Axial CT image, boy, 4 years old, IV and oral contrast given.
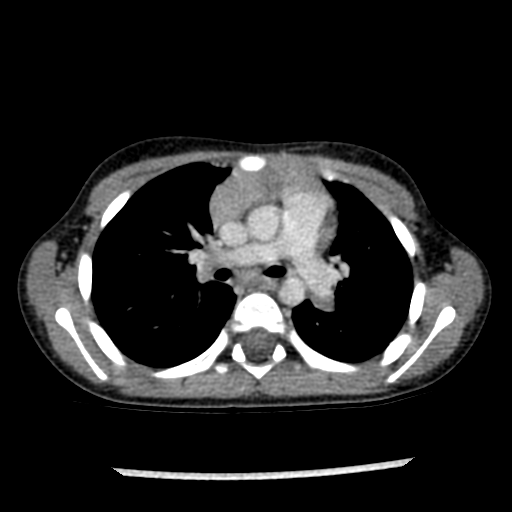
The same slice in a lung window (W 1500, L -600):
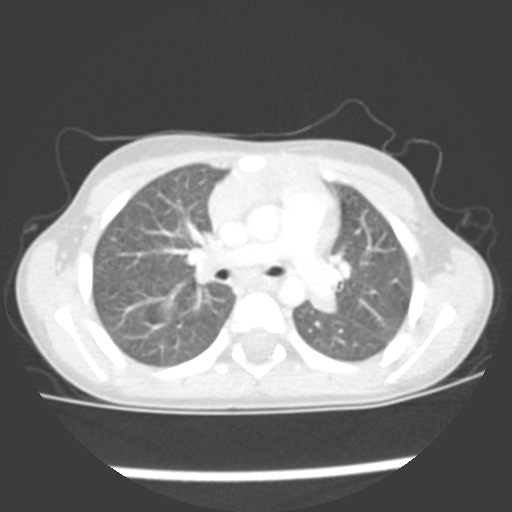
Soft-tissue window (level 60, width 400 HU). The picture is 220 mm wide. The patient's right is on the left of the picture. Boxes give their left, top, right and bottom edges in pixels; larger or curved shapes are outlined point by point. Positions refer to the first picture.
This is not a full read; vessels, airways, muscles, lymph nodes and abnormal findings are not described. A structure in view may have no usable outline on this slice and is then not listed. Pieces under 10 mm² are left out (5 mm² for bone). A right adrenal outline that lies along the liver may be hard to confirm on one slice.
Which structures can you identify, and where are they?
Right lung: outline (194, 163) (225, 169) (227, 174) (215, 185) (207, 202) (211, 231) (200, 233) (189, 227) (198, 245) (185, 252) (186, 261) (193, 267) (199, 284) (212, 281) (219, 270) (227, 270) (229, 274) (223, 282) (230, 287) (235, 301) (215, 339) (199, 354) (175, 365) (147, 365) (125, 354) (98, 317) (92, 298) (94, 250) (107, 225) (138, 190) (170, 170)
Thymus: outline (257, 171) (276, 171) (284, 183) (284, 193) (274, 199) (250, 204) (239, 218) (226, 219) (214, 231) (209, 206) (212, 193) (230, 175) (240, 176) (247, 172)
Spinal canal: left=244, top=327, right=273, bottom=360
Esophagus: left=245, top=277, right=278, bottom=293
Left lung: outline (339, 184) (355, 189) (386, 220) (405, 253) (411, 271) (411, 295) (401, 325) (380, 351) (359, 361) (335, 359) (315, 349) (299, 334) (292, 317) (294, 309) (305, 301) (322, 312) (334, 312) (338, 287) (351, 275) (352, 269) (342, 253) (331, 252) (340, 228) (339, 201) (334, 188)
Bones: outline (61, 307) (64, 307) (69, 312) (73, 326) (82, 345) (96, 365) (105, 374) (105, 379) (101, 379) (95, 373) (83, 356) (70, 333) (56, 321) (55, 313); left=78, top=254, right=91, bottom=300; outline (89, 322) (96, 324) (105, 332) (120, 354) (124, 362) (123, 365) (118, 365) (104, 353) (90, 330); left=101, top=192, right=129, bottom=226; outline (223, 330) (227, 336) (227, 342) (215, 357) (212, 363) (206, 369) (198, 371) (191, 375) (175, 378) (164, 378) (155, 375) (158, 372) (179, 366) (193, 360) (205, 352) (216, 341); left=216, top=365, right=226, bottom=373; outline (236, 344) (240, 345) (245, 357) (243, 362) (246, 365) (254, 367) (271, 365) (270, 368) (261, 377) (256, 377) (247, 370) (241, 362) (233, 358) (232, 352); left=234, top=293, right=283, bottom=332; left=240, top=156, right=264, bottom=170; left=272, top=345, right=285, bottom=361; outline (292, 331) (306, 346) (313, 351) (331, 360) (352, 366) (355, 369) (353, 371) (348, 372) (340, 372) (327, 371) (316, 367) (312, 367) (305, 360) (291, 341) (290, 334); left=381, top=334, right=410, bottom=365; outline (446, 306) (450, 306) (455, 312) (454, 318) (451, 322) (443, 327) (431, 339) (418, 357) (399, 376) (393, 381) (388, 381) (388, 378) (396, 372) (424, 343) (433, 329) (440, 312); left=390, top=217, right=415, bottom=255; left=409, top=283, right=425, bottom=324
Skin surface: outline (162, 136) (200, 136) (246, 142) (346, 142) (372, 149) (396, 162) (411, 177) (434, 215) (477, 255) (487, 272) (489, 308) (467, 353) (446, 375) (421, 389) (384, 401) (344, 406) (183, 410) (117, 403) (75, 385) (47, 359) (25, 323) (18, 300) (20, 268) (33, 244) (63, 214) (91, 173) (106, 158) (135, 142)